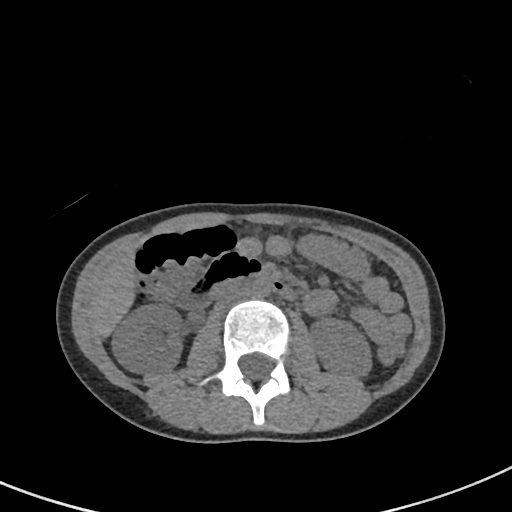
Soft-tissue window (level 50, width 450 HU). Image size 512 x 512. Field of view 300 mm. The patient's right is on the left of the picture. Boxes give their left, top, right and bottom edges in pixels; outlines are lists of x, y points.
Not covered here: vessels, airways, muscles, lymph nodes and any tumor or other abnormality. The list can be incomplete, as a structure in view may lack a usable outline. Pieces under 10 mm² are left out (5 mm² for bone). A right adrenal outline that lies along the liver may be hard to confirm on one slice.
Transverse CT slice, girl, 14 years old.
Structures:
| Structure | Location |
|---|---|
| Liver | outline (131, 245) (134, 245) (131, 259) (133, 300) (111, 333) (106, 338) (103, 338) (98, 333) (93, 318) (92, 308) (96, 286) (110, 263) |
| Duodenum | outline (230, 250) (236, 250) (247, 256) (258, 258) (263, 262) (262, 270) (253, 278) (240, 277) (216, 283) (211, 289) (211, 297) (200, 306) (188, 311) (179, 309) (176, 301) (180, 295) (209, 262) |
| Small intestine | left=239, top=234, right=293, bottom=256; outline (268, 261) (276, 262) (285, 267) (298, 280) (306, 292) (322, 288) (334, 291) (338, 298) (334, 310) (324, 315) (312, 316) (304, 310) (298, 300) (291, 302) (278, 296) (272, 291) (269, 283) (259, 277); outline (375, 276) (386, 278) (389, 283) (389, 289) (403, 298) (404, 306) (401, 311) (411, 321) (411, 333) (394, 333) (386, 340) (374, 343) (350, 316) (349, 311) (351, 308) (372, 303) (363, 294) (360, 286) |
| Large intestine | outline (219, 223) (228, 223) (237, 232) (236, 247) (207, 261) (173, 303) (138, 296) (133, 259) (144, 238) (159, 232); left=294, top=234, right=371, bottom=281; left=377, top=334, right=406, bottom=366 |
| Right kidney | outline (149, 303) (168, 304) (177, 310) (183, 320) (182, 350) (178, 362) (173, 367) (162, 371) (137, 373) (124, 368) (118, 362) (111, 342) (121, 321) (134, 309) |
| Left kidney | outline (328, 318) (351, 322) (362, 333) (372, 356) (372, 367) (366, 375) (360, 377) (336, 375) (324, 367) (314, 345) (310, 327) (313, 322) |
| Bones | outline (252, 300) (267, 302) (280, 310) (288, 329) (285, 350) (279, 359) (289, 389) (266, 402) (261, 424) (254, 422) (252, 407) (245, 398) (223, 392) (222, 381) (217, 376) (226, 364) (226, 318) (232, 308) with a hole (255, 350) (279, 360) (271, 373) (273, 378) (256, 394) (241, 379) (242, 375) (237, 366) (237, 360) (242, 354) |
| Skin surface | outline (199, 202) (278, 202) (332, 208) (377, 222) (410, 241) (425, 257) (435, 275) (445, 321) (441, 354) (417, 394) (392, 416) (369, 429) (338, 439) (314, 442) (181, 441) (142, 429) (101, 402) (75, 374) (60, 345) (56, 302) (62, 280) (76, 257) (110, 228) (147, 212) |